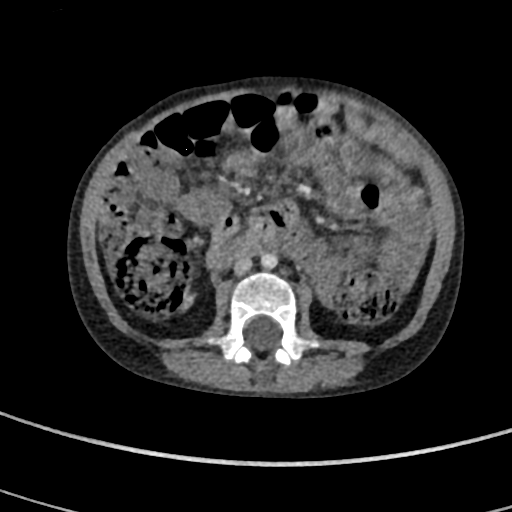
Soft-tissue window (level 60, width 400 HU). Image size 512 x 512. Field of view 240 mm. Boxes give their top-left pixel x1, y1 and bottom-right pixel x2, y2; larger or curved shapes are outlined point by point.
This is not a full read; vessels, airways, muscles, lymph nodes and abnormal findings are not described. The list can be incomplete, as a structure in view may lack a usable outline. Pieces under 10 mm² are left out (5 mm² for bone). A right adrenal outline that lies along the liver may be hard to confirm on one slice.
Axial CT, girl, 4 years old, with contrast.
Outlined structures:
Small intestine: outline [321, 113, 332, 117, 343, 132, 383, 153, 425, 195, 433, 231, 423, 263, 408, 292, 395, 277, 379, 267, 352, 265, 338, 278, 331, 293, 330, 307, 326, 307, 305, 270, 278, 251, 245, 257, 234, 262, 224, 273, 219, 273, 205, 263, 211, 242, 210, 232, 156, 203, 140, 190, 150, 174, 172, 171, 179, 175, 180, 196, 193, 186, 207, 184, 233, 203, 241, 220, 254, 206, 291, 197, 320, 234, 369, 234, 372, 226, 368, 221, 341, 219, 330, 214, 325, 208, 325, 192, 318, 180, 303, 168, 285, 165, 280, 158, 278, 144, 284, 131]; x1=221 y1=147 x2=260 y2=177; about 54.1 cm² on this slice
Large intestine: outline [285, 88, 323, 94, 366, 114, 408, 147, 417, 167, 404, 169, 381, 148, 352, 133, 344, 123, 344, 111, 340, 107, 334, 115, 320, 111, 289, 124, 279, 134, 268, 156, 257, 155, 242, 137, 231, 136, 221, 143, 212, 162, 150, 171, 140, 181, 138, 192, 188, 224, 201, 255, 199, 280, 193, 304, 176, 318, 151, 321, 132, 313, 111, 281, 98, 230, 102, 192, 120, 152, 149, 125, 184, 106, 244, 92, 275, 96]; outline [354, 267, 371, 268, 384, 272, 397, 283, 401, 291, 401, 302, 398, 309, 379, 325, 348, 324, 340, 320, 335, 313, 333, 294, 336, 286, 344, 274]; about 57.0 cm² on this slice
Skeleton: outline [264, 273, 282, 280, 291, 290, 295, 306, 293, 322, 295, 336, 304, 342, 308, 340, 316, 342, 315, 347, 305, 346, 299, 358, 290, 358, 288, 364, 277, 360, 275, 355, 279, 349, 284, 348, 281, 343, 283, 329, 277, 320, 266, 313, 250, 316, 242, 326, 242, 345, 250, 353, 246, 361, 237, 362, 233, 358, 227, 359, 222, 346, 224, 343, 222, 339, 231, 329, 232, 299, 239, 284, 251, 276]
Outer skin contour: outline [259, 76, 325, 79, 374, 96, 402, 115, 425, 137, 453, 178, 464, 218, 463, 262, 455, 306, 443, 335, 430, 354, 413, 370, 391, 383, 354, 394, 308, 399, 223, 395, 177, 387, 143, 377, 117, 363, 92, 338, 78, 313, 68, 276, 68, 222, 78, 184, 100, 149, 124, 125, 176, 92]